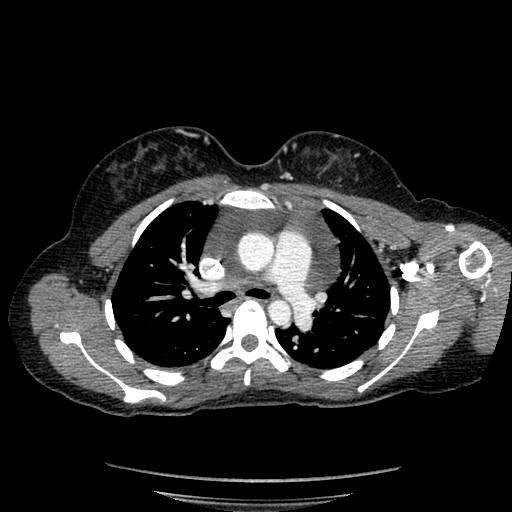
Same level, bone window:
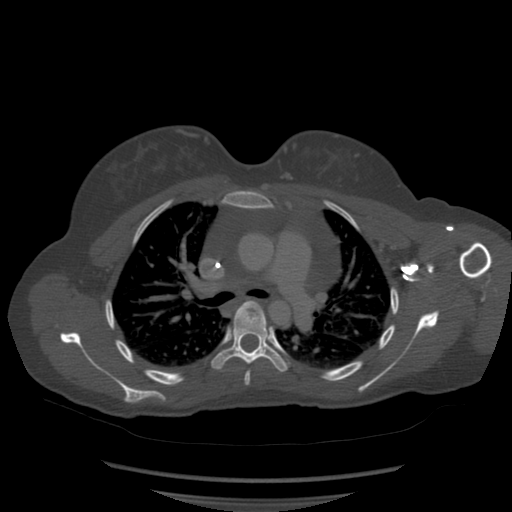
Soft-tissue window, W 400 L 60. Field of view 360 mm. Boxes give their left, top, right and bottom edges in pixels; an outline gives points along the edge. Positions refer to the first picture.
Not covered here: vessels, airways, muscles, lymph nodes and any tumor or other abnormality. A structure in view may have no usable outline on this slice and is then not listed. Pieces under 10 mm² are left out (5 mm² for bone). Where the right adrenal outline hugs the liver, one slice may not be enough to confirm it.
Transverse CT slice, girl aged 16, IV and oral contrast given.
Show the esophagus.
At left=223, top=299, right=241, bottom=311.
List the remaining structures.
Right breast: outline (168, 126) (192, 126) (210, 134) (230, 159) (229, 168) (181, 179) (138, 202) (99, 233) (88, 234) (78, 230) (72, 221) (74, 204) (94, 168) (126, 142)
Right lung: outline (184, 202) (197, 202) (217, 209) (205, 232) (199, 257) (195, 263) (188, 259) (186, 237) (192, 231) (190, 228) (179, 242) (178, 258) (167, 258) (183, 278) (177, 282) (179, 291) (150, 295) (138, 301) (165, 302) (180, 296) (190, 304) (196, 298) (212, 298) (221, 292) (229, 292) (232, 297) (217, 306) (220, 315) (227, 320) (220, 326) (223, 335) (219, 342) (193, 361) (164, 365) (143, 357) (128, 344) (114, 314) (112, 296) (124, 265) (144, 231) (163, 212) with a hole (155, 280) (172, 285) (155, 286) (152, 283) with a hole (160, 309) (163, 312) (155, 320) (146, 314) with a hole (174, 315) (181, 318) (171, 324) (169, 320)
Vertebral canal: left=241, top=335, right=257, bottom=351
Left breast: outline (307, 131) (340, 134) (376, 151) (387, 160) (412, 194) (412, 207) (402, 210) (378, 199) (276, 178) (268, 167) (270, 159) (289, 139)
Left lung: outline (325, 209) (343, 217) (370, 244) (389, 283) (389, 310) (383, 330) (373, 346) (343, 365) (316, 368) (292, 358) (278, 341) (276, 331) (292, 325) (302, 332) (308, 331) (314, 312) (323, 306) (327, 290) (340, 272) (338, 240) (323, 217)
Bone: outline (72, 331) (76, 331) (79, 334) (81, 343) (86, 353) (100, 367) (130, 387) (138, 389) (156, 390) (165, 397) (165, 400) (163, 401) (153, 396) (146, 397) (136, 402) (125, 401) (125, 392) (117, 382) (110, 376) (92, 365) (76, 344) (65, 344) (59, 338) (61, 332); left=105, top=300, right=114, bottom=329; outline (117, 339) (121, 340) (130, 350) (134, 360) (132, 363) (125, 359) (118, 351) (115, 345) (115, 341); outline (170, 199) (172, 200) (172, 202) (149, 222) (133, 244) (132, 240) (136, 229) (144, 218) (158, 206); left=144, top=369, right=183, bottom=385; outline (248, 300) (253, 300) (261, 307) (266, 318) (266, 326) (273, 327) (275, 338) (284, 353) (278, 349) (276, 351) (288, 362) (288, 367) (285, 371) (280, 372) (267, 358) (258, 358) (247, 363) (238, 357) (232, 357) (224, 363) (222, 370) (211, 366) (210, 362) (212, 359) (220, 351) (232, 345) (232, 338) (225, 343) (222, 342) (228, 327) (231, 328) (233, 326) (235, 309) with a hole (246, 334) (253, 334) (258, 339) (258, 345) (251, 351) (246, 351) (240, 343); left=221, top=190, right=273, bottom=208; left=244, top=370, right=250, bottom=385; outline (357, 360) (361, 361) (362, 363) (359, 369) (341, 380) (328, 381) (322, 377) (327, 371) (344, 366); outline (324, 200) (332, 202) (345, 210) (355, 220) (359, 229) (357, 229) (340, 213) (328, 207) (323, 202); outline (434, 310) (438, 310) (439, 314) (437, 323) (430, 330) (422, 328) (414, 338) (406, 352) (396, 363) (365, 389) (359, 391) (358, 388) (361, 385) (363, 385) (384, 370) (402, 353) (414, 334) (415, 327) (420, 316) (423, 313) (427, 313); outline (391, 324) (393, 324) (395, 327) (394, 334) (387, 344) (380, 349) (379, 339) (384, 331); left=390, top=287, right=399, bottom=314; left=458, top=241, right=492, bottom=278
Body surface (skin): outline (170, 126) (200, 128) (211, 134) (233, 157) (247, 164) (266, 160) (286, 141) (303, 132) (340, 134) (379, 153) (416, 196) (471, 210) (510, 232) (510, 296) (493, 350) (479, 377) (468, 385) (448, 391) (407, 391) (350, 407) (290, 403) (204, 409) (178, 416) (113, 415) (72, 401) (36, 380) (24, 363) (10, 325) (10, 303) (16, 287) (35, 258) (67, 230) (76, 196) (94, 166) (123, 142) (150, 130)